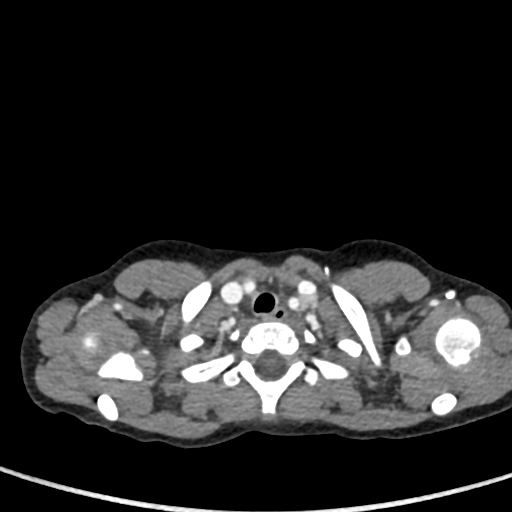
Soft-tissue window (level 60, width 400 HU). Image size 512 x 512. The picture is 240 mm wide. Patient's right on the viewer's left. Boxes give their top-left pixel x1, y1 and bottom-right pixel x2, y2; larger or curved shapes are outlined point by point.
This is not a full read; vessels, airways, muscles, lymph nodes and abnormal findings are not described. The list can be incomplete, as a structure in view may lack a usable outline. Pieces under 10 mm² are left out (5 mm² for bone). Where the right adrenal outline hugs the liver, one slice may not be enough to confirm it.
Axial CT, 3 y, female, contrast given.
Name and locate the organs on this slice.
| Organ or tissue | Where |
|---|---|
| Spinal canal | x1=256 y1=350 x2=286 y2=381 |
| Esophagus | x1=262 y1=306 x2=288 y2=321 |
| Skeleton | x1=97 y1=394 x2=117 y2=420; x1=98 y1=352 x2=142 y2=380; x1=180 y1=334 x2=202 y2=351; outline [203, 282, 208, 282, 210, 284, 209, 296, 198, 312, 187, 322, 184, 320, 182, 314, 183, 301, 189, 292]; outline [228, 355, 231, 355, 233, 357, 233, 360, 220, 372, 204, 381, 190, 382, 184, 377, 182, 373, 185, 369, 193, 365, 208, 362, 214, 359, 223, 358]; outline [243, 360, 250, 363, 255, 375, 264, 382, 274, 382, 279, 380, 286, 374, 291, 365, 298, 361, 302, 362, 304, 367, 280, 394, 275, 403, 273, 413, 265, 413, 262, 411, 262, 399, 260, 395, 239, 371, 236, 373, 239, 379, 237, 383, 234, 385, 227, 385, 224, 381, 224, 375, 236, 367]; x1=242 y1=322 x2=298 y2=354; x1=305 y1=369 x2=317 y2=384; x1=313 y1=359 x2=347 y2=378; outline [335, 285, 339, 286, 353, 296, 362, 307, 366, 316, 372, 342, 379, 358, 379, 364, 376, 364, 374, 362, 361, 338, 339, 306, 332, 288]; x1=338 y1=339 x2=361 y2=357; x1=396 y1=338 x2=410 y2=355; x1=432 y1=393 x2=456 y2=414; x1=436 y1=318 x2=480 y2=366 |
| Outer skin contour | outline [366, 238, 408, 248, 441, 270, 474, 282, 510, 301, 510, 411, 446, 433, 411, 439, 251, 433, 199, 449, 178, 449, 127, 439, 48, 411, 30, 396, 26, 388, 20, 352, 24, 334, 36, 309, 57, 290, 103, 270, 143, 244, 156, 240, 185, 240, 218, 248, 268, 251, 327, 248] |